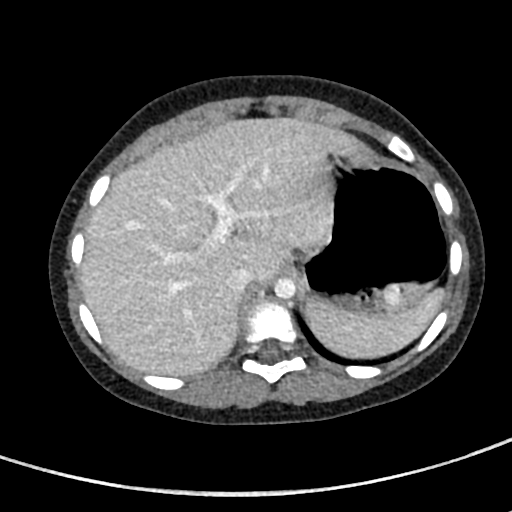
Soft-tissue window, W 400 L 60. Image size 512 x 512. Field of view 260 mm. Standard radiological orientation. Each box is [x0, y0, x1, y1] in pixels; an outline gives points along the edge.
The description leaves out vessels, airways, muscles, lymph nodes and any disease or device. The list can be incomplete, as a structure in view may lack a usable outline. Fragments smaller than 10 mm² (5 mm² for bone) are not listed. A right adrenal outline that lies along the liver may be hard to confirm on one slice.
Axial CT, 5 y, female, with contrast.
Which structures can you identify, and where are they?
The vertebral canal is at [255, 340, 286, 364]. Left lung at outline 382,169 402,172 414,178 424,189 412,184 386,185 368,193 358,203 353,216 337,216 336,197 346,177 352,176 356,178 359,172 368,172 371,170 379,172. The liver is at outline 268,117 297,118 332,126 365,144 374,156 364,159 342,151 328,154 331,198 327,233 317,243 300,250 276,276 246,288 239,299 238,335 224,359 201,373 177,377 155,375 129,365 106,343 84,294 83,244 94,211 113,180 157,148 224,122. Spleen: outline 439,288 445,290 444,300 425,329 400,349 373,358 349,358 330,350 313,334 303,313 305,300 312,298 364,316 394,316 417,306. Stomach: outline 332,154 365,162 381,156 392,158 419,173 435,195 447,233 448,265 438,284 403,310 390,314 353,311 319,299 300,283 303,253 319,245 331,228. Bone at [72, 236, 83, 261]; [80, 307, 99, 339]; [90, 177, 108, 203]; [147, 376, 180, 389]; outline 295,358 299,358 302,360 303,367 300,369 288,371 273,381 270,381 257,373 248,371 244,367 244,364 249,360 263,365 273,365 285,360 291,360; [249, 304, 294, 341]; [348, 366, 377, 377]; [390, 138, 412, 159]; [421, 314, 445, 347]; [435, 185, 451, 211]; [450, 244, 461, 271]. Body surface (skin): outline 257,74 324,78 358,88 383,100 406,117 444,156 469,193 481,229 485,259 483,292 477,314 452,362 432,381 408,395 356,413 304,423 218,425 187,421 137,407 110,393 83,367 62,331 50,291 49,249 59,212 83,169 134,113 155,98 201,80.